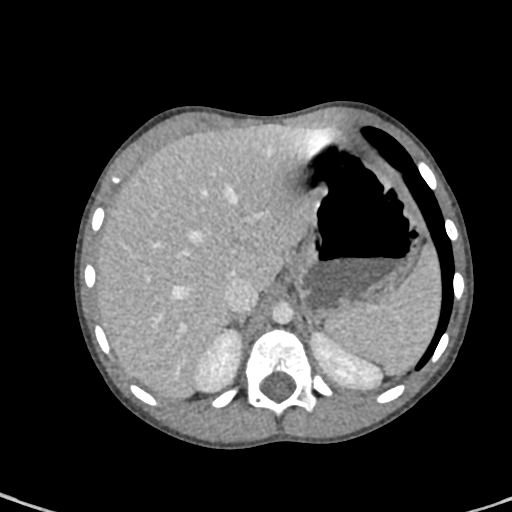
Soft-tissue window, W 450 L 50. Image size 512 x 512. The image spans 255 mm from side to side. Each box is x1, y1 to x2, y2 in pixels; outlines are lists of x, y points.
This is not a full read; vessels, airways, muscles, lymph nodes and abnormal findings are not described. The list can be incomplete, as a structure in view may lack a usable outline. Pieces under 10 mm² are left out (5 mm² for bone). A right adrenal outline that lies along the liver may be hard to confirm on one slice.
Pediatric CT, axial slice, male aged 5, contrast given.
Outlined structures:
Liver: outline [266, 125, 334, 128, 343, 134, 341, 138, 331, 139, 318, 147, 293, 172, 291, 188, 303, 204, 306, 226, 275, 279, 262, 290, 242, 277, 227, 281, 222, 296, 230, 316, 229, 323, 195, 357, 189, 373, 190, 394, 184, 398, 168, 397, 134, 378, 119, 361, 108, 337, 97, 281, 99, 248, 106, 218, 132, 175, 169, 144, 207, 132]
Right kidney: outline [229, 329, 236, 330, 241, 337, 240, 361, 232, 382, 214, 392, 195, 389, 192, 386, 191, 380, 192, 371, 198, 358, 221, 333]
Right adrenal gland: x1=238 y1=315 x2=245 y2=327
Spinal canal: outline [275, 373, 287, 374, 292, 379, 294, 384, 293, 390, 287, 397, 281, 399, 273, 399, 268, 396, 262, 389, 262, 385, 266, 378]
Stomach: outline [333, 141, 357, 149, 393, 180, 419, 221, 422, 243, 415, 265, 395, 286, 317, 318, 305, 308, 295, 286, 298, 258, 308, 234, 309, 219, 306, 205, 294, 189, 294, 178, 305, 161]
Left adrenal gland: x1=308 y1=325 x2=322 y2=332
Left kidney: outline [313, 332, 319, 332, 327, 336, 342, 350, 376, 365, 382, 372, 379, 385, 373, 389, 362, 390, 340, 385, 330, 379, 322, 371, 312, 353, 310, 336]
Spleen: outline [425, 243, 432, 247, 438, 267, 440, 300, 437, 321, 413, 366, 402, 374, 387, 375, 376, 363, 340, 347, 324, 332, 324, 323, 331, 315, 379, 297, 399, 285, 417, 265]
Left lung: outline [368, 127, 388, 134, 409, 155, 419, 175, 433, 193, 451, 245, 453, 258, 451, 310, 439, 340, 423, 363, 420, 361, 432, 343, 442, 312, 440, 256, 422, 210, 404, 180, 404, 173, 367, 139, 363, 129]
Skeleton: x1=84 y1=265 x2=95 y2=286; x1=92 y1=208 x2=104 y2=230; x1=95 y1=326 x2=109 y2=353; x1=112 y1=178 x2=117 y2=181; x1=131 y1=385 x2=156 y2=405; x1=212 y1=390 x2=235 y2=407; outline [273, 330, 283, 330, 298, 339, 309, 365, 311, 379, 319, 376, 331, 391, 330, 395, 325, 395, 318, 391, 312, 382, 310, 393, 315, 403, 310, 410, 292, 404, 277, 413, 268, 407, 257, 407, 249, 401, 246, 374, 248, 360, 258, 339] with a hole [274, 369, 286, 372, 296, 383, 294, 392, 279, 404, 269, 399, 259, 389, 260, 382]; x1=377 y1=385 x2=403 y2=402; x1=419 y1=163 x2=436 y2=188; x1=432 y1=334 x2=448 y2=361; x1=446 y1=220 x2=457 y2=239; x1=454 y1=273 x2=463 y2=298
Outer skin contour: outline [337, 101, 366, 104, 405, 128, 429, 153, 457, 204, 469, 247, 472, 298, 455, 358, 441, 379, 405, 412, 372, 431, 343, 441, 286, 441, 221, 449, 193, 444, 157, 429, 131, 412, 109, 388, 90, 355, 78, 318, 74, 292, 76, 241, 84, 209, 98, 178, 132, 133, 154, 116, 173, 108, 205, 106, 268, 115]